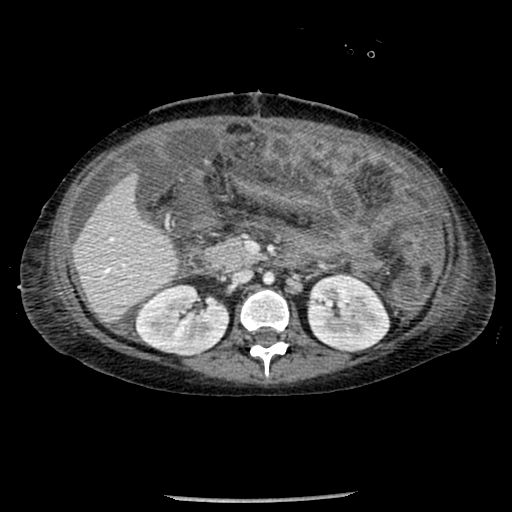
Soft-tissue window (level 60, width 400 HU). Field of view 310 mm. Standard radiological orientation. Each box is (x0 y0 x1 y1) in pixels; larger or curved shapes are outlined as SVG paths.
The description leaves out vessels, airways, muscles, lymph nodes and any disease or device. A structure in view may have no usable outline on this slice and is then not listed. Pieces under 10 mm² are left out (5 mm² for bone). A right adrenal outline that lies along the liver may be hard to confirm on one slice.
Pediatric CT, axial slice, girl aged 8, IV contrast given.
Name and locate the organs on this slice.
Liver: outline M135 168L139 169L135 208L145 221L160 229L169 239L175 253L176 271L169 281L140 299L115 321H105L95 313L86 298L72 248L102 198Z. The right kidney is at outline M180 284L190 285L196 291L190 311L197 313L209 306L221 304L229 313V321L222 336L209 348L191 355L163 351L148 344L135 326L138 313L148 300L162 290Z. Duodenum: outline M191 246H195L201 250L202 262L210 267L208 272L184 273L180 270V251L183 248Z; outline M283 255L297 256L299 258L298 265L295 267L273 266L272 262L279 256Z. The pancreas is at outline M237 236L241 238L242 247L247 252L250 254H260L267 258L257 264L243 267L237 270L220 267L204 259L203 254L206 248Z. Vertebral canal: outline M262 327H271L277 334L275 342L270 347L262 346L254 340V333L259 328Z. Left kidney at outline M333 275H347L363 282L376 294L385 309L389 318L388 328L382 337L369 347L357 351H342L324 343L312 332L308 320L310 290L321 279Z. The bone is at outline M263 290H270L279 295L285 301L288 312V322L281 331L270 325H261L254 330H249L241 321L240 315L245 302L250 296Z; outline M278 342H283L287 344V346L284 353H275L270 358L268 374L266 375L263 359L259 356H253L250 353V350L255 345H260L264 348H268Z. Body surface (skin): outline M254 91L328 104L383 124L410 140L441 169L475 219L495 272L491 315L484 329L472 341L397 375L352 389L307 395L224 397L173 393L130 383L65 355L44 339L29 320L22 304L20 262L42 208L72 167L112 131L154 108L197 96Z.